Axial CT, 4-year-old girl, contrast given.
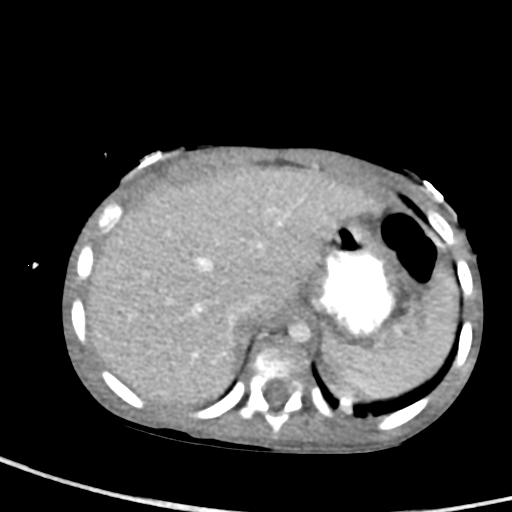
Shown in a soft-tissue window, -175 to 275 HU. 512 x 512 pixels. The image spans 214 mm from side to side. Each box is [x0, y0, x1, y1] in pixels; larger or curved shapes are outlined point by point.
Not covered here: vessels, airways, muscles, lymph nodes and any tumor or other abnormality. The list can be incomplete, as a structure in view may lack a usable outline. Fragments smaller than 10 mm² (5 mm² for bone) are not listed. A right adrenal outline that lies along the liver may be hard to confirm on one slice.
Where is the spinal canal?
Outline 270,380 279,380 286,383 289,386 290,393 285,403 281,405 272,405 266,401 262,393 262,388.
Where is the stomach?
Outline 338,220 356,224 369,235 388,261 396,279 393,315 378,333 367,339 356,339 341,331 304,295 304,283 319,259 332,224.
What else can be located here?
- Left lung: [323, 387, 336, 404]; outline 437,376 439,376 438,381 424,395 414,401 382,413 375,414 372,411 372,408 375,406 379,408 386,408 390,405 404,402 417,390 431,382
- Liver: outline 264,168 296,170 331,178 367,193 380,204 351,217 336,218 329,224 310,272 283,309 272,317 248,313 241,318 235,335 236,371 218,396 195,408 173,407 145,399 101,361 89,336 87,288 106,237 136,205 150,196 215,176
- Spleen: outline 440,261 445,263 451,276 456,313 453,340 439,367 424,381 395,395 375,397 351,387 326,360 324,340 327,334 336,334 356,345 380,345 397,337 420,310
- Large intestine: outline 384,204 409,212 439,245 441,257 436,263 430,281 422,289 406,279 378,239 374,228 374,216
- Left kidney: [332, 374, 360, 399]
- Bones: [72, 300, 85, 340]; [77, 246, 93, 277]; [99, 205, 121, 230]; [103, 372, 142, 407]; outline 239,382 243,385 243,392 237,402 229,409 215,417 204,418 198,417 196,415 197,413 223,399; outline 263,353 268,354 269,358 272,360 276,359 283,362 288,362 287,373 283,376 271,377 262,386 261,392 267,404 267,409 264,412 256,410 249,417 244,417 240,412 248,404 251,394 250,383 258,372 255,366 256,359 259,355; outline 297,383 300,387 301,392 301,405 298,409 290,411 287,414 286,420 277,430 275,430 267,420 266,415 268,414 271,416 279,416 283,413 286,403 298,388; [312, 388, 329, 415]; outline 423,399 427,401 422,409 404,423 390,429 383,429 380,427 381,423 388,416; [429, 212, 455, 243]; [456, 323, 471, 365]; [458, 260, 472, 295]
- Skin surface: outline 204,144 305,146 351,152 358,158 404,174 443,208 476,259 483,323 477,357 465,384 433,422 406,441 386,449 361,453 278,453 132,423 108,411 91,395 73,367 62,324 64,277 75,240 90,214 119,181 162,160 170,152